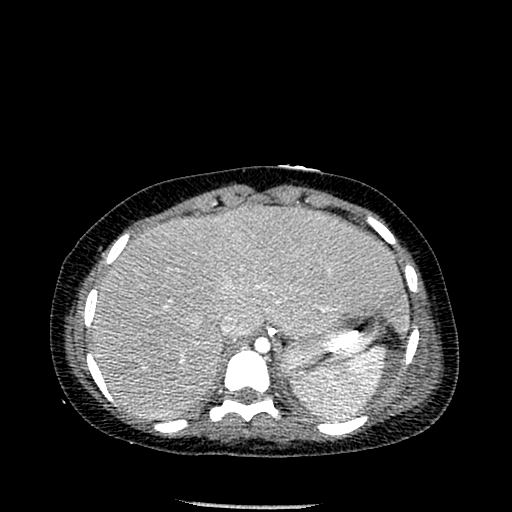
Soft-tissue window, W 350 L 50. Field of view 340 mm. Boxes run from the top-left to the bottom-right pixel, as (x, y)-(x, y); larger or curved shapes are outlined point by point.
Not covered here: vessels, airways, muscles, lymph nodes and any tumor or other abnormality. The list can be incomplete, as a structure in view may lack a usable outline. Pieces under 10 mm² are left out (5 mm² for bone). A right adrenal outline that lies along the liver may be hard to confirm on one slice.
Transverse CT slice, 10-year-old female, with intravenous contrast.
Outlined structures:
[{"structure": "liver", "location": ["outline (266, 205) (324, 210) (383, 243) (396, 262) (409, 307) (409, 323) (403, 340) (387, 316) (377, 308) (352, 309) (322, 330) (295, 338) (285, 334) (279, 321) (265, 319) (251, 331) (222, 341) (214, 381) (202, 401) (192, 410) (177, 417) (151, 419) (125, 409) (104, 379) (93, 335) (100, 289) (113, 265) (139, 237) (168, 222)"]},
{"structure": "spinal canal", "location": ["(236, 388)-(259, 403)"]},
{"structure": "esophagus", "location": ["(264, 323)-(282, 338)"]},
{"structure": "stomach", "location": ["outline (359, 310) (374, 315) (377, 328) (370, 343) (357, 353) (331, 363) (301, 367) (289, 367) (282, 361) (281, 351) (290, 341) (319, 334) (344, 316)"]},
{"structure": "spleen", "location": ["outline (380, 344) (385, 348) (385, 355) (379, 380) (369, 401) (354, 416) (341, 421) (322, 419) (312, 413) (293, 393) (287, 378) (288, 372) (336, 364)"]},
{"structure": "skeleton", "location": ["(83, 290)-(97, 325)", "outline (88, 355) (91, 355) (101, 373) (106, 389) (111, 396) (110, 400) (102, 392) (88, 368)", "outline (126, 234) (128, 238) (125, 246) (114, 260) (108, 262) (106, 259) (112, 246) (122, 236)", "(156, 420)-(186, 432)", "outline (227, 399) (236, 401) (244, 405) (249, 405) (270, 399) (277, 411) (277, 414) (274, 416) (265, 411) (262, 411) (254, 414) (248, 420) (245, 420) (236, 412) (227, 412) (220, 419) (215, 421) (212, 420) (210, 416) (210, 411) (215, 407) (219, 407)", "(225, 349)-(269, 392)", "outline (361, 417) (365, 418) (365, 421) (360, 426) (344, 434) (327, 434) (321, 431) (319, 428) (319, 426) (324, 423) (342, 423)", "outline (369, 218) (373, 218) (382, 224) (389, 231) (393, 236) (393, 243) (390, 243) (384, 239) (368, 221)", "(405, 266)-(417, 291)", "(405, 330)-(418, 363)"]},
{"structure": "outer skin contour", "location": ["outline (276, 165) (303, 166) (363, 182) (396, 204) (424, 236) (445, 282) (459, 345) (457, 382) (444, 412) (427, 429) (403, 441) (367, 451) (315, 457) (253, 459) (228, 455) (173, 455) (121, 441) (96, 429) (64, 395) (50, 351) (52, 298) (61, 266) (69, 252) (104, 214) (148, 186) (193, 174)"]}]